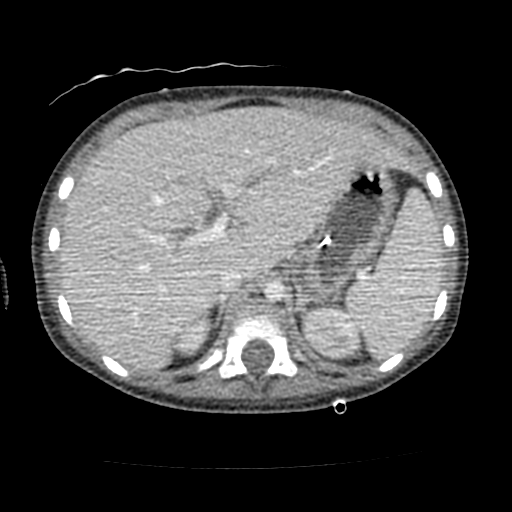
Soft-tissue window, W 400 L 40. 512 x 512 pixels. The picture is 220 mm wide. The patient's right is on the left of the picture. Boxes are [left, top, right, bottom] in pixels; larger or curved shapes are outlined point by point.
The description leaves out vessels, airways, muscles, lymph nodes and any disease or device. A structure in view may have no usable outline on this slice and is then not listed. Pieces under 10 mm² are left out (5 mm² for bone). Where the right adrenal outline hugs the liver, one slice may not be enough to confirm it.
CT, axial slice, male aged 2, with intravenous and oral contrast.
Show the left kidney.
Outline 318,307 338,308 344,310 350,316 357,328 361,343 360,351 355,357 347,359 329,358 315,351 307,343 301,331 302,317 307,311.
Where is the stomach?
Outline 363,165 388,171 397,192 395,210 374,255 354,274 336,300 324,301 304,282 308,237.
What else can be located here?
- Spinal canal: outline 253,340 260,340 265,342 273,352 271,364 264,371 252,371 242,361 241,356 245,345
- Liver: outline 245,107 290,108 365,129 401,152 419,170 423,181 400,167 361,163 305,238 283,258 247,281 237,270 221,275 216,303 178,333 171,347 168,365 146,368 123,362 104,350 79,326 68,306 61,275 60,248 66,208 74,185 102,149 144,124
- Spleen: outline 414,187 429,202 439,233 442,259 438,294 419,333 395,353 378,361 368,350 346,309 345,298 352,287 371,279 406,194
- Right adrenal gland: [211, 293, 226, 328]
- Left adrenal gland: [292, 277, 306, 311]
- Right kidney: outline 206,316 210,320 210,329 203,343 195,352 189,356 185,356 178,353 174,348 174,344 179,335 199,319
- Bones: [48, 228, 59, 250]; [58, 177, 73, 198]; [58, 295, 71, 323]; [103, 356, 127, 376]; [200, 350, 221, 369]; outline 249,318 269,322 277,329 276,334 285,339 289,359 296,368 296,371 292,375 268,372 274,359 274,349 265,338 259,336 250,338 241,349 240,359 246,369 245,372 228,377 221,375 220,368 226,358 229,338 234,336 236,333 235,329 245,320 249,321; [379, 354, 402, 371]; [426, 172, 441, 196]; [433, 291, 446, 319]; [443, 225, 454, 245]
- Skin surface: outline 208,84 311,86 354,92 392,108 426,138 454,185 463,211 468,242 467,274 457,321 447,341 433,356 388,387 342,405 289,413 228,414 175,409 131,396 83,370 56,347 40,316 31,264 36,210 53,169 78,135 120,102 161,88